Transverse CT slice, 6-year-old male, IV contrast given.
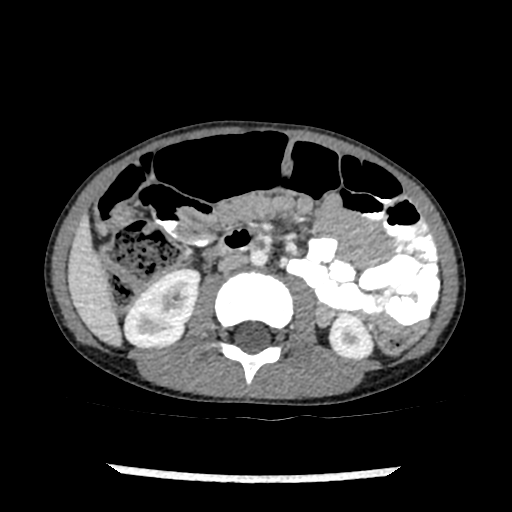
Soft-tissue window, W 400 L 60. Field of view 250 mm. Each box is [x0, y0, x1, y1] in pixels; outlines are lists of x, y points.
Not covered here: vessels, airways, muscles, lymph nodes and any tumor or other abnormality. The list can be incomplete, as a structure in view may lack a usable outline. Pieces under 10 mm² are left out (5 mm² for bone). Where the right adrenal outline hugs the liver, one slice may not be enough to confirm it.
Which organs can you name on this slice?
Liver, duodenum, small bowel, large bowel, right kidney and left kidney.
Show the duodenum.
Outline 242,227 250,228 256,232 257,235 252,245 243,251 229,254 218,253 216,251 216,245 219,239 225,233 236,228.
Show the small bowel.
Outline 344,152 373,160 394,173 423,215 437,249 440,281 439,294 427,317 398,328 382,329 341,310 322,328 316,322 313,291 298,276 286,271 290,258 301,259 307,254 313,227 304,216 281,213 236,223 209,244 216,257 206,262 203,259 204,247 186,243 169,234 136,200 145,186 158,182 211,206 220,206 252,194 302,197 317,204 341,188 341,156.
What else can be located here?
- Liver: outline 84,213 87,217 91,242 99,258 122,336 120,346 108,345 90,331 80,317 70,295 67,278 68,259
- Large bowel: outline 255,128 276,129 335,148 339,154 340,186 318,201 301,195 264,191 212,204 182,193 159,181 153,174 134,195 131,207 139,217 153,220 171,238 188,246 193,257 188,264 168,271 148,284 124,313 117,315 99,254 100,247 110,237 97,233 93,217 94,204 103,188 125,164 146,150 153,150 155,155 160,148 172,142; outline 423,320 429,320 429,325 424,333 407,349 395,355 385,353 380,349 377,342 377,337 381,332 396,331
- Right kidney: outline 182,269 193,269 199,274 193,309 183,325 182,334 163,347 144,348 134,345 124,332 124,320 130,308 149,286 160,278
- Left kidney: outline 340,313 346,313 356,317 369,331 373,340 373,347 370,353 365,357 349,358 340,356 330,345 330,329 334,320
- Bone: outline 251,272 271,276 287,288 291,296 293,312 289,321 282,327 273,327 258,319 245,319 233,325 224,326 218,319 215,301 221,287 230,278 241,273; outline 221,344 234,345 249,355 255,355 269,347 278,347 280,349 280,354 274,362 262,364 257,369 250,382 248,383 245,377 245,372 242,364 237,360 233,360 226,357 222,351
- Body surface (skin): outline 217,123 266,129 299,126 339,134 409,174 429,191 457,239 464,266 465,292 459,318 449,339 424,368 393,387 332,405 210,403 177,399 133,385 99,368 73,347 52,313 44,278 50,236 65,205 93,172 114,158 166,134